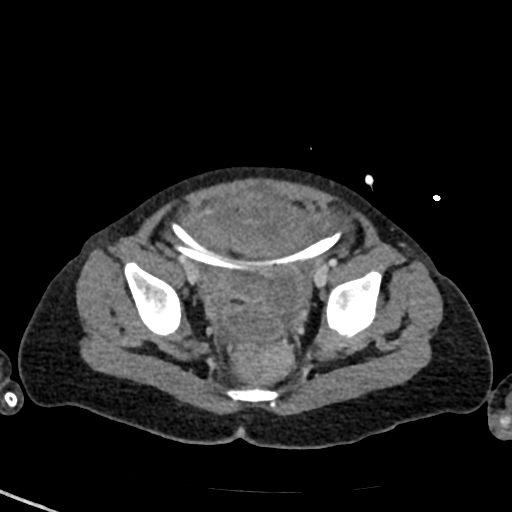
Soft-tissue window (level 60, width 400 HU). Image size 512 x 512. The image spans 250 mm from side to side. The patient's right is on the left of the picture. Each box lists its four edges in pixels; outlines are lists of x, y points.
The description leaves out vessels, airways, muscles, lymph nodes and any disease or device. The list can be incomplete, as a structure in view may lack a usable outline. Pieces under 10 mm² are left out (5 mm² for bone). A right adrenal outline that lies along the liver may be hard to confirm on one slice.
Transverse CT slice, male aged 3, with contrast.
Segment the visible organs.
Large intestine: outline (189, 210) (197, 210) (199, 212) (199, 227) (202, 234) (213, 245) (216, 246) (219, 249) (219, 251) (210, 249) (197, 243) (185, 231) (180, 219) (182, 214); outline (323, 208) (339, 210) (353, 221) (355, 237) (352, 243) (307, 268) (303, 301) (297, 309) (285, 314) (284, 328) (278, 337) (258, 340) (232, 336) (222, 325) (220, 303) (237, 296) (242, 289) (242, 280) (234, 271) (234, 263) (260, 261) (290, 251) (307, 234) (308, 212); 20.1 cm²
Urinary bladder: outline (243, 192) (265, 194) (297, 207) (307, 220) (302, 239) (290, 249) (269, 256) (247, 256) (213, 243) (201, 227) (205, 209) (216, 201); left=209, top=272, right=240, bottom=296; 14.2 cm²
Rectum: left=230, top=341, right=293, bottom=384; 5.5 cm²
Bones: left=6, top=393, right=15, bottom=405; left=125, top=263, right=179, bottom=334; left=231, top=390, right=275, bottom=401; left=327, top=272, right=380, bottom=336
Skin surface: outline (228, 166) (281, 166) (326, 176) (362, 194) (404, 230) (463, 293) (481, 325) (495, 368) (501, 374) (510, 375) (510, 439) (498, 436) (482, 416) (472, 412) (418, 419) (359, 441) (317, 449) (278, 449) (242, 441) (215, 445) (181, 443) (68, 406) (34, 404) (1, 415) (1, 352) (10, 351) (18, 344) (44, 291) (84, 243) (163, 188) (195, 174)